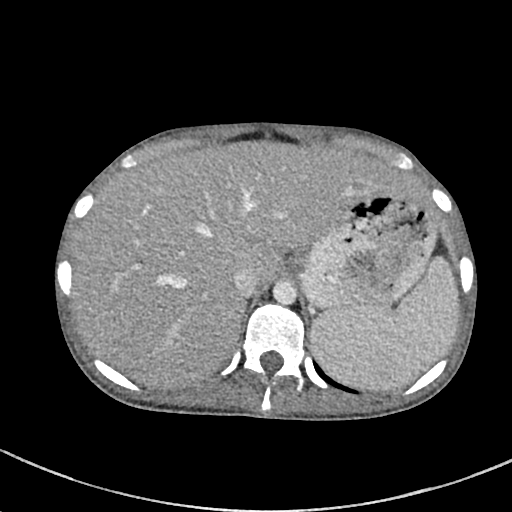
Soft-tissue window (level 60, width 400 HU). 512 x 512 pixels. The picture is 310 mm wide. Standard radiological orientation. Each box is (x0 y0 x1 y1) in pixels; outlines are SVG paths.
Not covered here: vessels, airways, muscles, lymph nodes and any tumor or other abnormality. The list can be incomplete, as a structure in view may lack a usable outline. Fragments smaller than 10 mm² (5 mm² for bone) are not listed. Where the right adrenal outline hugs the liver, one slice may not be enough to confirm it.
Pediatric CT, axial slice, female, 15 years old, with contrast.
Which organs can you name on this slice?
Liver, vertebral canal, stomach and spleen.
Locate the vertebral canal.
Outline M269 352L277 353L282 361L281 366L275 372L272 373L267 372L261 363L262 356L265 353Z.
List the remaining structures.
Liver: outline M244 141L358 152L373 156L394 169L413 173L425 186L429 199L448 225L458 264H454L435 218L424 206L391 190L368 193L342 207L308 240L283 257L279 274L266 282L248 301L235 349L210 378L181 388L145 389L109 362L91 355L72 323L69 301L74 267L69 246L74 225L90 211L95 194L118 172L203 148Z; area 182.2 cm²
Stomach: outline M384 191L403 196L421 206L436 223L435 245L422 275L393 305H348L325 309L313 306L294 280L291 268L293 255L348 205L364 196Z; area 45.7 cm²
Spleen: outline M437 256H443L449 264L458 293L457 328L448 350L413 381L392 391L351 387L326 373L310 349L309 329L314 318L325 310L337 308L383 306L395 310Z; area 44.3 cm²
Bone: outline M65 261L69 264L71 268V285L68 294L63 291L58 281V268L60 264Z; outline M88 195L92 197V204L84 215L78 217L75 214V207L82 198Z; outline M96 360H99L121 374L137 389H131L112 381L96 367Z; (123 156 135 167); (222 352 239 374); outline M268 304L288 309L299 318L303 325L301 348L303 356L297 366L302 379L299 389L300 379L297 376L292 374L277 375L284 364V359L274 349L267 350L259 356L262 372L244 366L247 359L244 343L249 320L258 308Z; (262 388 270 409); outline M307 357L310 358L315 372L325 383L326 387L319 386L314 383L309 377L304 362V360Z; (398 154 411 168); outline M441 361H444L445 365L441 373L437 377L423 387L411 393H406L423 375Z; (432 190 451 211); outline M464 257L470 261L472 266L471 285L469 289L466 291L464 290L462 285L459 265L460 261Z
Body surface (skin): outline M225 122L329 124L366 130L404 147L449 192L459 208L473 251L477 298L465 355L453 376L433 396L397 413L338 421L170 413L122 403L101 390L80 368L64 339L54 292L56 252L72 204L98 174L138 142L172 128Z